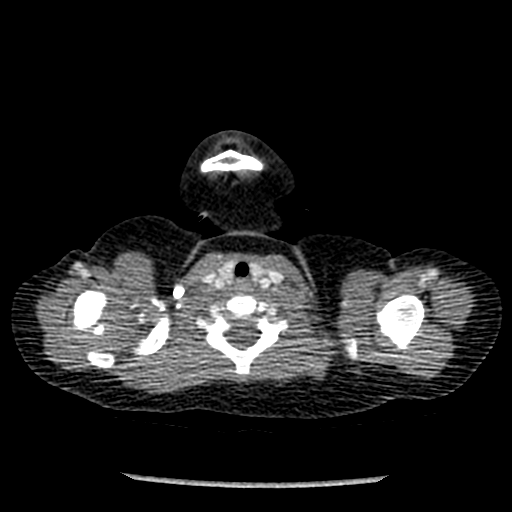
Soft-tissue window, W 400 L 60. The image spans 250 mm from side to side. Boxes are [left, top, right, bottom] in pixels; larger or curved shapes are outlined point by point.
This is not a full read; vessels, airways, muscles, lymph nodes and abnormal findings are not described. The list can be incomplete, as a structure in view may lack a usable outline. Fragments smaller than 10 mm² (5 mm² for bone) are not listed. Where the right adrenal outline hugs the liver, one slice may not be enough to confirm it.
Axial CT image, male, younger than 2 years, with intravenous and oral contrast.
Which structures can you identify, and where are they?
Spinal canal: [224, 322, 259, 349]
Esophagus: [233, 278, 252, 293]
Bones: [74, 291, 106, 329]; [88, 352, 113, 367]; [94, 325, 103, 334]; outline 164,317 166,317 168,320 168,336 164,343 153,353 138,353 136,349 140,346 142,340 144,340 149,335 160,320 160,318; outline 213,306 218,308 216,313 229,325 229,327 222,332 222,335 232,347 238,350 247,349 254,345 261,337 262,331 257,326 258,319 265,317 271,324 276,324 284,320 287,326 278,333 277,339 270,346 261,351 252,360 249,364 248,373 237,373 235,371 236,364 229,357 223,356 225,355 223,352 208,343 206,339 208,334 206,328 199,326 197,323 198,320 202,320 209,325 215,322 216,318 211,311; [201, 150, 262, 171]; [226, 296, 267, 316]; [348, 339, 356, 357]; [377, 295, 424, 348]
Skin surface: outline 224,131 255,136 270,146 288,166 292,186 280,209 280,224 286,234 342,234 394,252 438,249 473,264 490,277 501,301 500,326 487,355 466,381 453,391 432,399 393,401 344,417 294,420 208,411 144,413 109,409 49,384 29,367 12,329 12,303 22,283 130,218 156,215 188,221 190,217 179,192 182,171 200,142